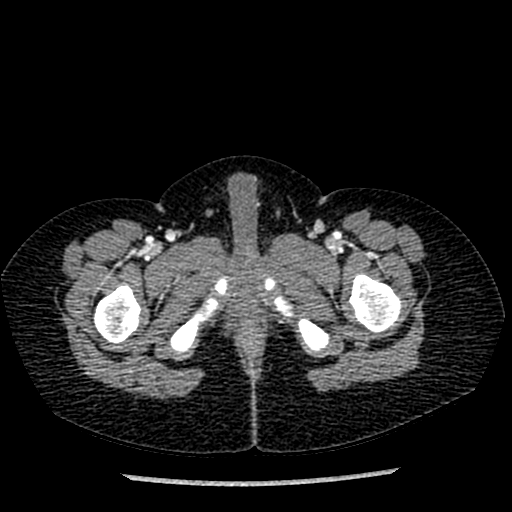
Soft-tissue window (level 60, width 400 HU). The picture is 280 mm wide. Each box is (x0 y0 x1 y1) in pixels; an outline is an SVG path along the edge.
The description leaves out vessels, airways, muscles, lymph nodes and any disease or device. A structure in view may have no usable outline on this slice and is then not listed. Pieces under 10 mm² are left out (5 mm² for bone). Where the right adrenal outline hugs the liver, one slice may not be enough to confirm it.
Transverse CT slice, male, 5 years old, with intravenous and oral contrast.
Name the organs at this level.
Right proximal femur and left proximal femur.
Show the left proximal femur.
Outline M358 275H365L375 282L385 284L399 301V311L394 322L380 331L369 329L355 315L350 298L354 279Z.
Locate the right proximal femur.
Outline M121 286H127L131 289L140 310L137 327L123 340L113 342L104 337L99 331L95 322V313L100 301Z.
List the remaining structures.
- Other bones: outline M210 298L214 299L217 302V306L205 319L199 320L197 322L196 334L192 344L184 351L174 349L170 341L172 336L179 328L192 319L198 312H206L208 310L206 307L208 304L207 301Z; (215 278 226 294); (265 278 274 290); (274 297 291 315); outline M302 319L308 320L328 335V342L322 348L318 350L312 349L304 341L299 330V322Z
- Skin surface: outline M229 156H259L280 162L328 190L361 187L400 192L429 204L455 223L486 263L502 303V319L495 344L472 389L459 399L384 435L340 449L298 455H271L259 451L200 456L161 453L108 439L59 416L34 383L16 344L1 298V269L38 227L64 210L106 198H153L192 170Z